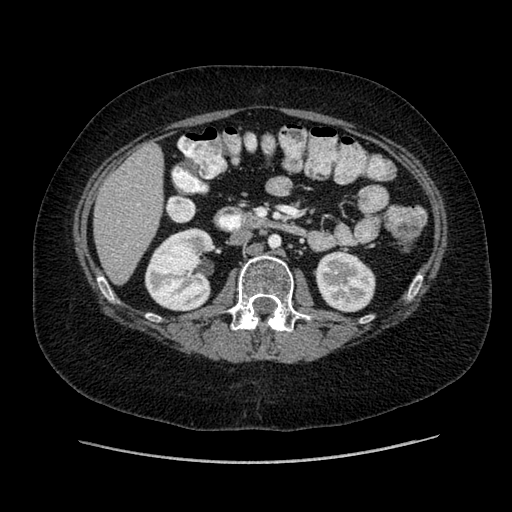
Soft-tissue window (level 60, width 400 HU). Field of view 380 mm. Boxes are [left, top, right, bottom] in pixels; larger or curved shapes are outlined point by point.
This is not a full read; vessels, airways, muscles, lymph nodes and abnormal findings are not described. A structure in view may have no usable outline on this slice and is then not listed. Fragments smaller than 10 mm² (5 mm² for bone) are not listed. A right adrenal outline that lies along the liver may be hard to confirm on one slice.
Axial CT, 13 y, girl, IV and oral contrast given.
Anatomy:
- Liver: outline 149,142 157,143 162,151 162,215 151,242 129,279 125,284 117,285 107,276 96,250 94,207 107,176 130,153; 39.4 cm²
- Duodenum: outline 225,206 237,207 256,217 265,218 272,222 303,228 306,230 307,235 303,236 284,229 269,226 255,228 239,228 231,232 222,231 218,229 213,222 216,213; 6.9 cm²
- Small intestine: outline 279,175 287,176 292,182 293,188 287,195 270,195 266,191 266,182 270,178; outline 369,184 381,185 389,193 389,199 380,212 380,228 376,237 363,244 335,245 323,252 313,251 307,241 308,234 311,231 326,230 332,233 338,222 345,223 351,229 362,218 355,197 360,189; 16.3 cm²
- Large intestine: outline 290,122 297,122 307,130 315,125 337,128 341,134 352,136 366,151 387,156 395,165 396,176 381,181 357,176 346,184 340,184 331,177 315,180 303,171 288,173 281,165 278,148 277,159 269,162 261,147 250,154 243,146 239,166 236,167 228,158 227,169 209,180 209,192 190,194 195,204 191,219 178,222 170,216 165,207 166,201 178,195 170,173 185,158 176,147 184,132 197,131 209,124 219,128 232,123 240,130 250,129 255,134 271,132 277,141 280,127; outline 393,202 402,206 417,204 422,206 426,211 426,223 417,238 417,245 410,251 402,251 396,246 392,234 384,223 384,213 387,207; 64.1 cm²
- Right kidney: outline 188,229 204,231 212,243 211,249 199,260 199,270 208,281 209,293 196,307 188,310 170,309 158,303 150,294 145,282 145,273 156,249 169,237; 22.6 cm²
- Left kidney: outline 336,251 356,256 375,276 375,292 372,299 364,307 353,312 340,311 327,304 316,282 319,261 325,255; 15.8 cm²
- Bones: outline 99,277 104,278 109,285 114,297 112,301 110,301 98,287 97,279; [146, 313, 160, 321]; outline 261,256 283,260 293,281 291,307 295,312 309,316 308,319 300,315 292,323 292,330 276,330 268,323 269,319 274,316 278,305 273,298 265,295 256,297 252,302 253,315 257,318 257,323 253,328 231,328 233,317 229,310 238,303 241,272 250,260; [359, 314, 373, 323]; outline 418,275 422,278 421,285 418,288 416,294 412,298 408,299 406,294 408,290 411,288 410,287 413,284 413,280
- Skin surface: outline 223,64 308,66 366,78 406,100 447,144 475,192 485,228 491,276 491,313 485,339 471,366 455,381 412,405 339,427 305,431 198,431 157,423 93,401 69,385 48,362 34,329 32,252 40,206 56,169 89,121 123,92 176,70